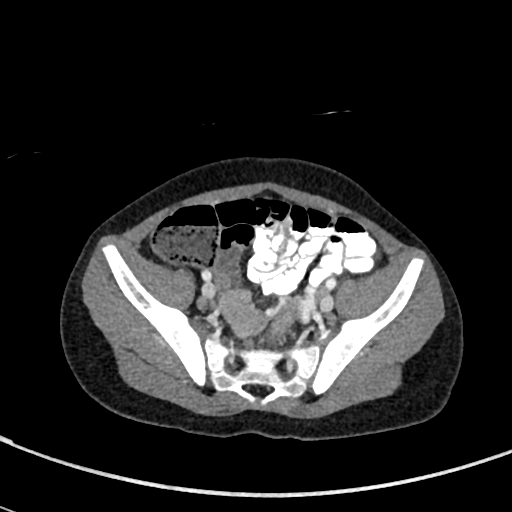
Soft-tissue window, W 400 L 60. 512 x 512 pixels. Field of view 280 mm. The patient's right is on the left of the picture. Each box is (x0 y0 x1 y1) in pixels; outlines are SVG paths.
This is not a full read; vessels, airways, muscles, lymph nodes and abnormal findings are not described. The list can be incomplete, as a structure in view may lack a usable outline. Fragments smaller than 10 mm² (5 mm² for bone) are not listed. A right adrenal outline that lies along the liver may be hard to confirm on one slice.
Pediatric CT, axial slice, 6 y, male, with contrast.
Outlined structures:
- Large intestine: outline M200 203H209L213 206L219 224L215 265L210 269H201L188 265H174L158 257L150 248V235L154 227L177 208Z; outline M286 311H290L294 317L293 329L287 341L282 346L274 349H269L260 345L259 341L269 325L278 315Z
- Small intestine: outline M257 195L282 198L362 224L377 242L381 258L370 271L350 273L343 270L338 275L326 277L317 288V309L307 323L300 324L294 313L286 309L279 312L261 332L240 339L225 320L218 304L214 270L218 261L221 224L214 202Z with a hole M247 247L254 251L246 263L248 279L261 286L263 295L272 293L276 296L264 311L255 306L252 292L242 284L239 262Z
- Bones: outline M108 245L116 248L134 277L150 295L160 303L179 310L187 318L188 324L199 338L203 353L205 379L202 385L192 378L162 335L125 296L103 251V248Z; outline M207 340H217L228 351L223 358L222 369L233 378L248 367L247 360L242 355L247 352L263 351L281 354L273 362L272 369L279 380L284 383L289 382L297 375L298 363L291 355L293 350L316 346L319 349L318 358L311 375L302 378L305 383L302 392L296 395H281L262 403L275 390L269 383L252 381L241 385V389L253 397L252 401L236 391L216 388L212 371L208 365L205 348Z; outline M414 258L423 262L412 292L403 308L364 344L327 389L316 393L312 385L328 344L341 331L345 322L364 318L377 310L392 294Z
- Skin surface: outline M240 156L293 157L338 170L361 185L433 253L459 303L463 354L451 394L432 418L384 433L325 441L259 436L215 438L125 419L102 407L79 385L62 348L60 306L70 272L89 236L111 215L166 180L209 162Z